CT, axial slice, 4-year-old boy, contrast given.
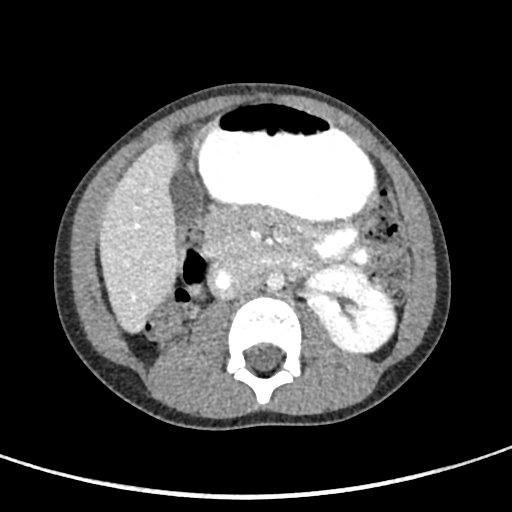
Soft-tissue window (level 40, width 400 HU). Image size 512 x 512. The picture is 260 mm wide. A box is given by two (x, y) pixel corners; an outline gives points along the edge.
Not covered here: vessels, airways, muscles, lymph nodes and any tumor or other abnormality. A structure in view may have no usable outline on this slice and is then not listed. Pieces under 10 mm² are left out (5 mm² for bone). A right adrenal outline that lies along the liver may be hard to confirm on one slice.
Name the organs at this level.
Liver, large intestine, gallbladder, stomach, small intestine, duodenum, pancreas and left kidney.
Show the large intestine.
Outline (188, 228) (199, 228) (203, 232) (203, 250) (209, 259) (205, 283) (211, 299) (193, 311) (188, 340) (171, 349) (160, 350) (154, 342) (143, 336) (142, 330) (146, 318) (176, 282) (178, 267) (176, 230); outline (379, 181) (390, 185) (394, 191) (412, 262) (411, 285) (405, 304) (401, 308) (396, 307) (389, 296) (370, 282) (367, 275) (370, 255) (360, 240) (360, 218) (374, 201).
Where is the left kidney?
Outline (334, 264) (358, 268) (368, 282) (393, 304) (393, 331) (374, 351) (364, 353) (340, 348) (330, 338) (323, 319) (307, 301) (306, 280).
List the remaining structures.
- Liver: outline (163, 139) (170, 141) (178, 156) (166, 184) (173, 215) (175, 278) (170, 290) (147, 314) (142, 327) (128, 332) (115, 313) (104, 275) (100, 249) (101, 222) (118, 183) (150, 147)
- Gallbladder: (168, 161)-(206, 227)
- Stomach: outline (258, 100) (297, 106) (331, 121) (350, 135) (367, 154) (374, 169) (375, 193) (369, 205) (347, 219) (318, 223) (268, 207) (230, 205) (213, 199) (205, 189) (197, 168) (202, 139) (219, 112)
- Small intestine: outline (209, 199) (226, 206) (269, 209) (313, 224) (355, 219) (359, 243) (369, 257) (365, 271) (350, 262) (318, 267) (319, 260) (306, 253) (285, 250) (261, 252) (258, 243) (271, 246) (274, 240) (252, 228) (227, 233) (221, 243) (223, 255) (212, 259) (205, 250) (205, 232) (201, 226)
- Duodenum: outline (273, 252) (306, 255) (313, 257) (317, 263) (313, 270) (302, 279) (293, 278) (282, 271) (252, 275) (245, 281) (239, 295) (234, 299) (221, 298) (209, 288) (207, 272) (214, 260) (223, 257) (249, 257)
- Pancreas: (223, 230)-(257, 255)
- Skeleton: outline (260, 297) (282, 301) (293, 310) (299, 324) (301, 340) (298, 355) (299, 374) (293, 376) (290, 382) (277, 386) (265, 403) (260, 403) (253, 389) (236, 379) (227, 368) (231, 357) (229, 334) (236, 313) (243, 305) with a hole (262, 341) (278, 345) (287, 354) (283, 366) (285, 368) (267, 379) (251, 374) (244, 367) (245, 362) (241, 354) (244, 349)
- Outer skin contour: outline (245, 82) (301, 86) (332, 96) (357, 110) (391, 141) (408, 162) (431, 199) (442, 227) (451, 286) (447, 318) (437, 343) (399, 388) (368, 410) (342, 421) (312, 426) (265, 425) (227, 430) (193, 429) (167, 423) (134, 407) (101, 382) (72, 347) (58, 315) (54, 294) (56, 236) (68, 200) (89, 168) (129, 129) (170, 102) (212, 86)